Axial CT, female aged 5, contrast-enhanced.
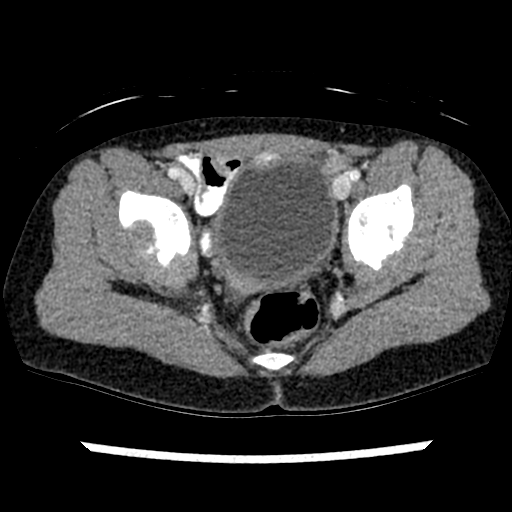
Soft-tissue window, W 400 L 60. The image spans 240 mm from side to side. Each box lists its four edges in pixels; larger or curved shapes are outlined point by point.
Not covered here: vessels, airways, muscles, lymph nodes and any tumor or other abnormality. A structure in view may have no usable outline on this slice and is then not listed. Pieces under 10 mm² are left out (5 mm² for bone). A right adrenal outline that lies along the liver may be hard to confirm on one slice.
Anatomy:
- Small bowel: outline (264, 152) (335, 152) (352, 155) (356, 160) (349, 168) (334, 176) (330, 176) (321, 166) (311, 162) (294, 162) (239, 171) (228, 182) (213, 225) (212, 240) (217, 255) (205, 256) (199, 249) (199, 238) (206, 218) (199, 215) (194, 206) (196, 179) (176, 161) (176, 158) (187, 153) (247, 155)
- Bladder: outline (297, 163) (314, 164) (329, 176) (337, 215) (333, 246) (324, 262) (301, 281) (274, 286) (253, 283) (240, 277) (226, 264) (214, 239) (214, 228) (226, 192) (232, 179) (245, 170)
- Rectum: outline (291, 288) (308, 288) (315, 293) (322, 313) (322, 323) (318, 331) (303, 341) (280, 349) (265, 350) (251, 344) (242, 328) (241, 316) (245, 305) (265, 292)
- Uterus with cervix: outline (224, 266) (233, 275) (241, 280) (263, 289) (261, 291) (252, 293) (246, 297) (232, 293) (227, 288) (224, 280) (222, 273) (222, 268)
- Bone: outline (128, 191) (165, 198) (181, 210) (187, 221) (189, 231) (189, 246) (185, 253) (176, 254) (164, 265) (158, 260) (157, 253) (154, 250) (149, 251) (155, 243) (155, 235) (154, 229) (148, 221) (139, 219) (128, 226) (121, 223) (119, 217) (120, 199); left=255, top=354, right=291, bottom=369; outline (402, 185) (406, 185) (411, 193) (413, 224) (401, 247) (386, 256) (381, 265) (375, 269) (353, 256) (348, 242) (348, 222) (353, 210) (360, 202) (371, 196) (391, 192)
- Body surface (skin): outline (216, 116) (293, 116) (388, 126) (433, 138) (468, 157) (510, 216) (510, 301) (485, 361) (462, 375) (368, 405) (334, 411) (271, 409) (253, 413) (207, 413) (167, 407) (30, 365) (16, 343) (1, 298) (1, 284) (26, 220) (45, 186) (67, 162) (106, 140) (143, 128)